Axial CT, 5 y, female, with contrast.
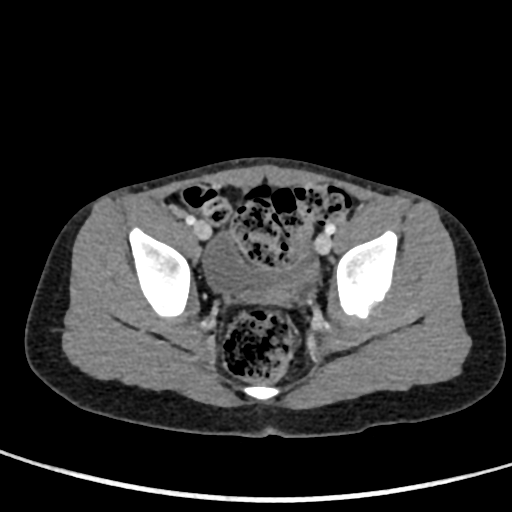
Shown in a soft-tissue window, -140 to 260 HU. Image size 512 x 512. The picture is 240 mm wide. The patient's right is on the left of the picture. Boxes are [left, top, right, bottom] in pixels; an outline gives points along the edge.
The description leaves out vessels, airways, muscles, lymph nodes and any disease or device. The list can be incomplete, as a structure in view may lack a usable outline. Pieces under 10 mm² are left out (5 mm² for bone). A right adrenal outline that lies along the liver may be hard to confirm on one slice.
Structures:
[{"structure": "large intestine", "location": ["[179, 185, 231, 226]", "outline 324,183 335,184 348,193 351,208 343,220 327,223 316,235 311,249 286,267 262,267 244,256 230,229 232,217 241,204 267,199 280,188 301,186 312,189"]},
{"structure": "urinary bladder", "location": ["outline 224,230 229,231 243,259 258,268 286,270 307,255 315,254 318,263 315,283 305,292 266,286 226,295 217,294 204,275 202,253 211,239"]},
{"structure": "rectum", "location": ["outline 247,308 265,308 279,312 299,333 301,349 296,366 280,381 267,385 246,383 229,375 222,365 220,345 224,332 230,319"]},
{"structure": "uterus and cervix", "location": ["[238, 289, 290, 305]"]},
{"structure": "small intestine", "location": ["[243, 181, 271, 199]"]},
{"structure": "skeleton", "location": ["outline 134,228 138,228 148,236 174,249 188,265 190,279 186,302 183,310 175,316 160,315 143,293 129,239", "[245, 386, 277, 398]", "outline 387,231 396,236 390,285 383,298 372,304 366,317 350,315 344,311 340,303 337,266 342,257 352,248 378,238"]},
{"structure": "outer skin contour", "location": ["outline 245,157 279,157 318,164 413,192 452,214 467,230 479,251 507,335 508,358 492,390 469,407 442,417 347,435 307,438 200,435 157,429 91,413 51,390 29,364 25,329 46,259 66,223 85,205 118,188"]}]